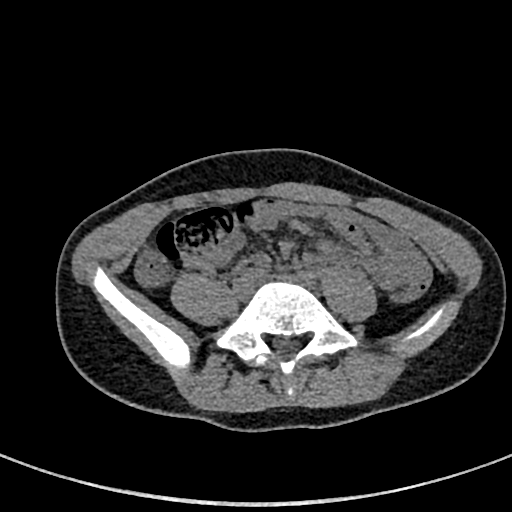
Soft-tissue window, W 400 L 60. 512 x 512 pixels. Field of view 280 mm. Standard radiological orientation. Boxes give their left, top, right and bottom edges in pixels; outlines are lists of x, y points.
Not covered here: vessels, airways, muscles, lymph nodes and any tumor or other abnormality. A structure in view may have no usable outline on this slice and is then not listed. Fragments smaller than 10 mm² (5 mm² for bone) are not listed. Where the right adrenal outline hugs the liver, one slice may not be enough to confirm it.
Axial CT, 13-year-old girl.
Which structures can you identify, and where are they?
Small intestine at outline (261, 198) (355, 209) (413, 240) (425, 252) (429, 262) (405, 283) (385, 287) (360, 265) (350, 261) (333, 261) (305, 270) (301, 255) (312, 245) (310, 237) (302, 231) (255, 231) (249, 227) (244, 246) (233, 255) (229, 264) (219, 269) (230, 268) (252, 252) (263, 250) (270, 254) (274, 265) (272, 275) (266, 280) (259, 284) (239, 285) (210, 273) (186, 269) (190, 260) (215, 251) (235, 231) (245, 226) (257, 213) (255, 202); left=276, top=239, right=296, bottom=260. The large intestine is at outline (246, 202) (253, 205) (254, 213) (243, 224) (235, 227) (218, 247) (188, 258) (177, 275) (164, 285) (148, 290) (139, 286) (133, 274) (134, 262) (161, 224) (204, 206) (228, 207); outline (430, 267) (433, 272) (433, 278) (431, 284) (422, 295) (417, 299) (407, 303) (394, 303) (389, 300) (389, 296) (394, 291) (409, 284). Skeleton at outline (98, 268) (101, 269) (118, 291) (136, 307) (182, 339) (188, 347) (189, 352) (189, 361) (184, 366) (174, 365) (166, 360) (144, 333) (97, 290) (94, 285) (94, 279); outline (280, 282) (299, 286) (310, 293) (354, 338) (355, 345) (319, 355) (310, 353) (296, 359) (313, 339) (315, 333) (312, 330) (301, 333) (293, 331) (288, 335) (263, 331) (259, 335) (269, 352) (262, 355) (265, 358) (262, 363) (256, 361) (256, 355) (244, 359) (233, 349) (218, 345) (217, 341) (237, 320) (258, 290) (266, 284); left=281, top=361, right=294, bottom=373; outline (439, 310) (441, 310) (441, 313) (431, 326) (419, 335) (408, 337) (422, 327). The outer skin contour is at outline (264, 148) (304, 150) (346, 164) (461, 217) (489, 241) (504, 271) (508, 305) (499, 341) (489, 359) (474, 375) (435, 397) (342, 425) (243, 432) (131, 407) (95, 388) (74, 368) (62, 347) (55, 315) (58, 261) (72, 231) (95, 211) (176, 166) (213, 154).